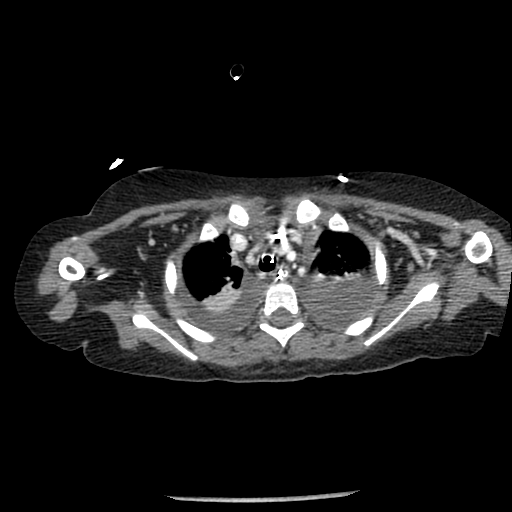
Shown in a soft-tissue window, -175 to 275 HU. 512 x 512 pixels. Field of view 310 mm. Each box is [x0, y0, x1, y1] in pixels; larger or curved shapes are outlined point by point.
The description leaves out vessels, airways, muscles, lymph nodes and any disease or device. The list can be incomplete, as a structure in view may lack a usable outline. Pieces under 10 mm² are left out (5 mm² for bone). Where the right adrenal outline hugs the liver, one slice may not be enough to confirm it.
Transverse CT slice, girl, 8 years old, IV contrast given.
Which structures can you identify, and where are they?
| Organ or tissue | Where |
|---|---|
| Spinal canal | [271, 308, 291, 326] |
| Right lung | [183, 236, 241, 297] |
| Left lung | [316, 231, 368, 273] |
| Esophagus | [274, 265, 289, 280] |
| Skeleton | [58, 257, 84, 280]; outline 138,313 143,314 159,329 196,356 196,358 192,359 184,354 159,332 150,328 140,328 136,326 132,318 135,314; [165, 262, 176, 293]; outline 179,319 208,333 213,339 209,342 202,342 195,339 181,328 177,322; [200, 223, 217, 239]; [228, 204, 248, 226]; outline 299,321 303,324 303,326 292,334 284,345 282,345 275,337 260,327 261,323 266,323 273,328 281,330 290,327; [263, 283, 298, 315]; [296, 199, 320, 223]; [329, 214, 348, 230]; outline 368,317 371,318 371,322 361,333 357,335 351,335 345,332 355,322; outline 431,283 436,283 438,287 435,294 429,301 422,301 417,303 404,313 389,329 378,338 368,345 364,343 390,324 409,305 416,294 424,286; [375, 246, 386, 283]; [465, 231, 492, 263] |
| Outer skin contour | outline 156,167 225,176 313,176 385,171 420,176 444,184 492,210 510,224 510,299 501,324 469,355 417,359 369,373 252,383 179,381 124,373 101,367 76,351 40,339 21,318 14,298 18,268 33,236 53,221 84,213 121,178 |